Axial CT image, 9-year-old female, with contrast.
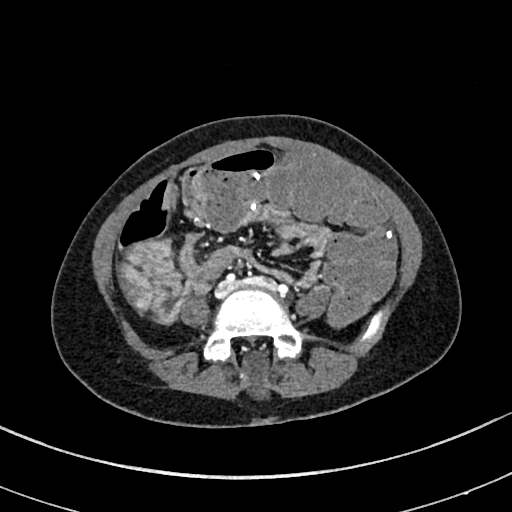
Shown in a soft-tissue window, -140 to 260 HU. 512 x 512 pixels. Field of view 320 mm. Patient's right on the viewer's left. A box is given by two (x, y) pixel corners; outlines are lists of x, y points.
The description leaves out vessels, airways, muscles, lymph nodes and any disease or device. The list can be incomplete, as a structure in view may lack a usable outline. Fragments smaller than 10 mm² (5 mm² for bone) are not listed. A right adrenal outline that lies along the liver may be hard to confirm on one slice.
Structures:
- Small bowel: outline (267, 203) (287, 210) (299, 220) (329, 228) (317, 278) (311, 287) (290, 285) (271, 273) (259, 271) (250, 261) (237, 256) (204, 296) (190, 297) (183, 303) (175, 323) (154, 323) (130, 306) (116, 277) (115, 268) (120, 257) (135, 245) (169, 239) (173, 267) (180, 274) (178, 256) (182, 243) (188, 234) (194, 233) (203, 233) (193, 246) (193, 259) (198, 265) (215, 250) (236, 245) (247, 249) (255, 263) (284, 271) (294, 280) (300, 278) (313, 251) (310, 245) (273, 256) (269, 251) (279, 245) (274, 226) (268, 222) (243, 225) (260, 206); (183, 209)-(195, 217); area 38.2 cm²
- Large bowel: outline (169, 176) (173, 178) (178, 195) (166, 231) (154, 239) (136, 242) (122, 251) (118, 247) (118, 237) (124, 221) (143, 197) (160, 181); outline (260, 147) (309, 154) (347, 170) (376, 194) (391, 218) (398, 252) (395, 280) (370, 310) (343, 328) (336, 329) (327, 321) (333, 291) (324, 278) (326, 245) (329, 237) (339, 231) (339, 225) (309, 222) (288, 208) (267, 201) (254, 209) (236, 229) (219, 232) (184, 203) (182, 184) (186, 170); area 79.1 cm²
- Bone: outline (244, 290) (257, 290) (269, 295) (278, 304) (291, 326) (302, 334) (299, 351) (293, 357) (285, 355) (280, 357) (273, 337) (257, 334) (231, 337) (230, 353) (223, 360) (205, 357) (204, 349) (207, 340) (216, 330) (217, 317) (222, 304) (233, 293); (363, 314)-(381, 338)
- Body surface (skin): outline (265, 114) (307, 116) (345, 130) (376, 152) (420, 196) (439, 225) (459, 281) (461, 317) (452, 344) (435, 364) (399, 387) (350, 409) (315, 419) (265, 427) (204, 429) (147, 421) (114, 408) (91, 392) (68, 369) (52, 334) (52, 293) (76, 231) (106, 190) (156, 146) (208, 122)